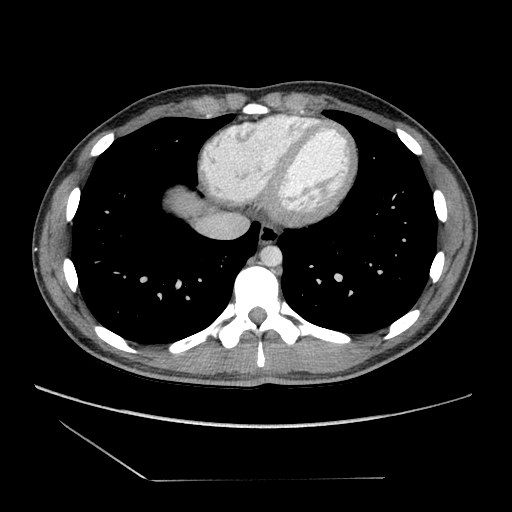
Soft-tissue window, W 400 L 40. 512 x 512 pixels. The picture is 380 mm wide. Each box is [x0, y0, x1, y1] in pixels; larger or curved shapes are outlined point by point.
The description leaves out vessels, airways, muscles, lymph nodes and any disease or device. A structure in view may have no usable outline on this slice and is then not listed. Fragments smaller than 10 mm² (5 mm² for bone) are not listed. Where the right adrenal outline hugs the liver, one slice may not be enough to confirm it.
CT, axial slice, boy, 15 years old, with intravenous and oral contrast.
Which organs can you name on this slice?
Right lung, liver, heart, spinal canal, esophagus and left lung.
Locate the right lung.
Outline 227,114 232,119 206,138 197,152 197,182 194,185 182,181 170,183 159,196 159,209 211,240 235,240 256,222 259,231 255,250 237,272 227,304 206,327 180,339 160,343 143,343 123,337 103,325 90,310 72,260 74,217 92,169 99,156 114,141 157,120 211,120 with a hole 141,275 148,277 143,284 138,279 with a hole 178,277 182,286 176,290 173,284.
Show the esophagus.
At [259, 225, 278, 244].
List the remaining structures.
Liver: [164, 186, 214, 218]
Heart: outline 276,113 333,120 345,128 355,144 357,167 348,191 329,214 306,225 287,227 255,207 224,205 203,188 198,178 199,153 221,128 233,121
Spinal canal: [247, 307, 267, 324]
Left lung: outline 327,110 358,116 394,134 417,159 431,191 437,219 435,254 427,280 415,302 389,324 363,333 331,329 305,319 290,306 282,290 284,256 278,239 285,230 307,228 334,214 358,176 358,144 344,125 325,115 with a hole 337,271 344,277 340,282 333,278
Bones: [63, 259, 77, 290]; [66, 188, 79, 220]; outline 108,134 112,134 113,136 113,139 110,144 100,153 93,155 91,152 92,148 101,138; outline 98,326 105,328 119,336 125,342 126,345 134,351 125,351 114,347 104,341 96,333 95,329; outline 253,266 262,267 273,274 277,282 277,300 281,306 285,303 303,320 344,334 349,339 340,344 323,340 311,333 301,333 292,344 288,344 274,329 260,330 267,313 263,308 254,306 248,312 248,317 255,325 255,329 244,330 234,346 227,348 222,343 219,333 236,317 235,313 219,321 203,341 182,352 174,353 170,349 174,343 206,329 228,305 236,302 236,279 243,270 with a hole 280,311 295,316 304,325 298,329 282,317 278,313; [244, 104, 267, 113]; [257, 344, 264, 366]; outline 414,310 417,310 419,313 416,320 409,327 397,335 387,338 386,336 390,332 392,324; outline 399,129 408,134 418,143 421,148 420,153 413,152 401,140 397,132; [430, 252, 444, 281]; [434, 190, 447, 221]
Skin surface: outline 300,80 352,86 395,106 425,128 462,173 475,204 477,239 463,286 440,325 416,347 372,371 343,381 307,386 264,385 238,389 155,381 110,367 85,351 66,333 46,304 36,282 32,262 36,217 44,195 65,158 86,135 110,117 163,90 194,84 259,88